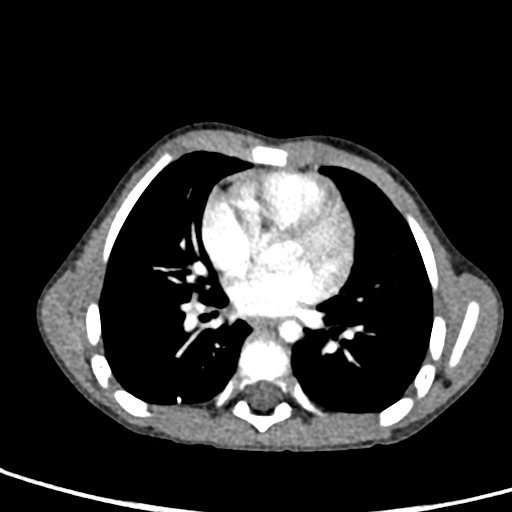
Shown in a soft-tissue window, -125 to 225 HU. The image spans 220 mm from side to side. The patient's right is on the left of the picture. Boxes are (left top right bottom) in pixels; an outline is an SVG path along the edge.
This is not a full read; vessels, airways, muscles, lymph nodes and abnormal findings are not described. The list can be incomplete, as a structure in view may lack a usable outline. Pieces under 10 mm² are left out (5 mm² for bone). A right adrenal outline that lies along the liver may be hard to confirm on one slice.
Pediatric CT, axial slice, 5-year-old boy, contrast given.
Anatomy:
Right lung: outline M195 152L219 154L247 165L213 184L199 216L198 234L194 215L189 218V241L194 257L182 265H149L153 272H160L169 282L191 286L189 298L177 305V310L183 314L181 329L187 335L173 355L177 367L182 364L184 352L206 330L215 332L241 321L250 331L241 339L229 378L208 399L185 401L178 392L172 403L147 401L129 391L108 362L100 301L112 250L132 209L165 168Z with a hole M182 233L186 234L188 243L187 256L177 244Z with a hole M215 337L228 346L216 351L214 361L209 353Z; (171 272 184 279); (200 248 207 264); (201 275 226 306)
Heart: outline M278 172H311L333 183L351 221L352 260L344 282L319 303L285 317L249 315L233 307L222 285L203 242L204 215L208 206L220 196L255 178Z
Spinal canal: (249 382 278 410)
Esophagus: (253 319 276 334)
Left lung: outline M329 167L358 174L374 184L389 200L409 228L431 291V330L423 359L400 397L379 411H340L326 407L305 392L292 368L295 345L309 331L327 333L332 327L318 307L340 292L355 263L356 227L340 189L324 172Z with a hole M360 323L364 326L362 333L352 340H343L342 347L333 354L321 353V346L328 336L335 338L347 325Z
Bones: (86 304 100 344); (92 355 110 387); outline M166 154L170 157V159L155 174L134 202L117 232L107 257L104 259V247L106 239L111 224L118 210L130 192L141 179Z; (114 391 149 416); (218 382 232 404); outline M241 401L246 403L249 412L255 416H271L274 414L276 407L282 403L287 404L290 408L289 415L286 418L271 424L262 432L252 423L237 416L234 413L236 405Z; (240 340 287 386); (252 146 286 165); (294 384 313 409); outline M404 398H408L412 401V405L408 412L396 422L389 425H382L380 422L381 413Z; outline M409 217L417 223L430 245L434 257L437 274V284L435 287L432 285L430 281L424 260L410 226Z; (415 365 434 396); (430 317 445 359); outline M472 302L476 303L478 306L477 318L458 361L454 365H451L450 359L460 330L462 328L468 306Z
Skin surface: outline M202 122L230 124L271 136L326 135L367 148L407 179L450 240L494 285L502 306V326L489 362L456 401L416 433L390 445L327 455H242L181 445L137 433L121 425L87 400L57 365L44 343L37 320L38 302L44 287L129 168L165 135Z